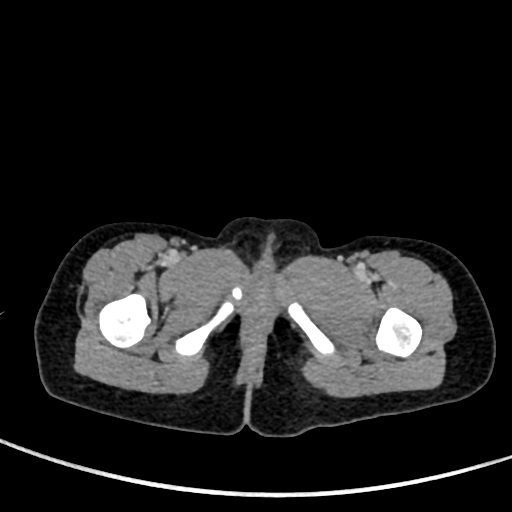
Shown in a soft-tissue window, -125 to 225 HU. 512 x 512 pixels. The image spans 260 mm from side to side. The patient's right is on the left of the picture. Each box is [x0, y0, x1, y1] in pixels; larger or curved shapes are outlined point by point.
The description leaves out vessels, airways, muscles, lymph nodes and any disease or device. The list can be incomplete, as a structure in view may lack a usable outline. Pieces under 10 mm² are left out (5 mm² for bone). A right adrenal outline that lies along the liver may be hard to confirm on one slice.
CT, axial slice, female aged 4, with contrast.
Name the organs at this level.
Upper right femur and upper left femur.
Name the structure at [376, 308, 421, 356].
Upper left femur.
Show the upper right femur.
At [99, 294, 150, 347].
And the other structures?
- Remaining bones: outline 227,302 229,302 232,305 232,310 209,331 201,347 195,353 185,355 177,351 176,342 179,339 208,324 217,315 223,305; [233, 288, 241, 298]; outline 293,303 296,303 301,308 309,320 329,340 333,346 333,350 331,352 323,353 315,347 305,331 291,316 288,309
- Body surface (skin): outline 243,217 297,220 329,244 373,235 398,236 424,240 448,250 472,275 491,317 495,360 487,381 475,393 454,403 286,438 249,432 203,435 147,426 70,405 46,390 36,362 34,324 56,269 81,237 100,226 125,221 163,223 211,233